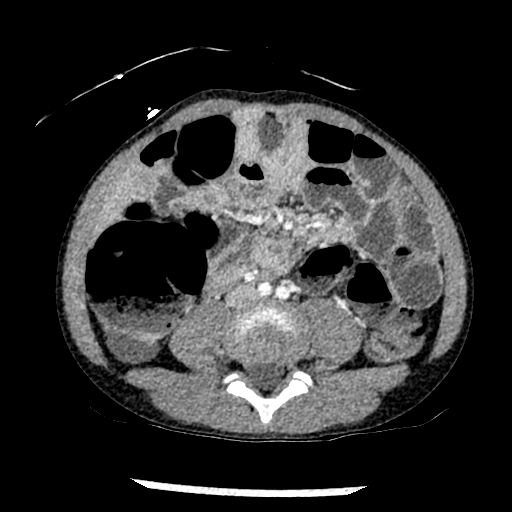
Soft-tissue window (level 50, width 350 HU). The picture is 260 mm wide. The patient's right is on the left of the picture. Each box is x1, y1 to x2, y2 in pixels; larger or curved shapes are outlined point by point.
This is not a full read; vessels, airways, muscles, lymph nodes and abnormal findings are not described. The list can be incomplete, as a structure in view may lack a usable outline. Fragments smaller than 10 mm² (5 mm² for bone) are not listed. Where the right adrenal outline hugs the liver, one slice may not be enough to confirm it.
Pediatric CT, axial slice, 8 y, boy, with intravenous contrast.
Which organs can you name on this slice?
Large intestine and small intestine.
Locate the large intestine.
Outline [133, 200, 148, 202, 163, 218, 179, 217, 190, 211, 202, 213, 216, 223, 219, 231, 208, 256, 208, 273, 201, 290, 177, 317, 155, 355, 143, 363, 126, 363, 110, 350, 84, 287, 87, 250, 101, 231, 116, 220]; outline [213, 113, 229, 115, 236, 125, 234, 152, 230, 165, 216, 179, 196, 186, 182, 185, 175, 179, 171, 170, 179, 130, 186, 122]; outline [334, 244, 343, 244, 358, 257, 375, 264, 398, 302, 426, 314, 423, 341, 412, 355, 389, 362, 370, 358, 365, 350, 367, 332, 338, 287, 321, 295, 309, 295, 300, 289, 295, 273, 298, 262, 313, 250].
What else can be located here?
- Small intestine: outline [248, 106, 281, 108, 357, 130, 378, 142, 396, 159, 421, 195, 439, 239, 443, 280, 441, 292, 433, 303, 422, 308, 401, 302, 378, 263, 353, 245, 338, 241, 321, 241, 308, 249, 281, 277, 260, 280, 260, 268, 255, 265, 246, 269, 230, 287, 207, 292, 205, 287, 211, 256, 221, 238, 220, 219, 278, 240, 306, 240, 342, 217, 342, 212, 334, 205, 310, 210, 289, 191, 272, 203, 257, 208, 214, 211, 180, 208, 164, 216, 149, 200, 130, 199, 90, 239, 121, 175, 142, 148, 166, 130, 177, 126, 168, 170, 178, 185, 198, 187, 222, 177, 232, 165, 238, 142, 238, 123, 232, 113]
- Bones: x1=226 y1=375 x2=235 y2=381; outline [298, 371, 307, 374, 311, 380, 311, 383, 306, 385, 307, 391, 286, 400, 272, 413, 270, 419, 267, 422, 262, 421, 259, 412, 248, 400, 241, 396, 236, 396, 227, 390, 228, 386, 232, 382, 241, 381, 247, 388, 252, 390, 261, 398, 275, 398, 289, 385, 293, 379, 295, 379, 294, 374]
- Skin surface: outline [210, 89, 296, 90, 347, 106, 414, 154, 447, 196, 463, 230, 471, 260, 473, 304, 470, 324, 461, 351, 446, 376, 427, 397, 403, 415, 360, 433, 309, 441, 237, 441, 182, 433, 150, 423, 116, 403, 90, 380, 73, 357, 58, 320, 55, 279, 60, 244, 76, 201, 100, 165, 155, 114, 188, 96]